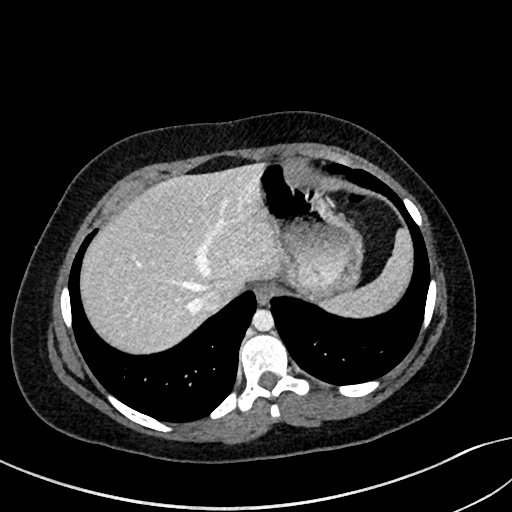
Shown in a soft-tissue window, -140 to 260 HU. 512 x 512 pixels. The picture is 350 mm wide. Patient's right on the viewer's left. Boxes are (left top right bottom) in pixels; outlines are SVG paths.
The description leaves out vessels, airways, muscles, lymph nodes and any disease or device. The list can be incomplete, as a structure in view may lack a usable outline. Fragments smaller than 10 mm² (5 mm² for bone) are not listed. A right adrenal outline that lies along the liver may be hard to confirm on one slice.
Transverse CT slice, girl aged 10, with contrast.
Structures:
[{"structure": "spinal canal", "location": ["(258 371 277 389)"]},
{"structure": "right lung", "location": ["outline M87 239L77 280L81 309L101 341L130 356H151L171 350L233 300L247 292L253 294L255 308L239 342L233 384L223 400L206 415L188 421L157 419L119 399L94 374L76 340L69 285L72 265Z"], "area": "about 55.3 cm² on this slice"},
{"structure": "left lung", "location": ["outline M331 165L362 170L374 176L401 201L419 229L429 267L423 318L409 350L382 375L341 385L325 381L297 363L276 326L273 299L300 300L348 320L375 318L395 308L405 296L414 273L415 252L410 228L394 202L375 189L355 183L346 173L330 170Z"], "area": "about 50.3 cm² on this slice"},
{"structure": "esophagus", "location": ["(255 285 271 304)"], "area": "about 1.2 cm² on this slice"},
{"structure": "liver", "location": ["outline M259 163L264 165L257 179L256 193L275 236L279 255L277 277L246 283L232 299L166 349L131 353L106 341L90 323L80 290L86 252L102 227L126 204L158 182Z"], "area": "about 120.3 cm² on this slice"},
{"structure": "spleen", "location": ["outline M401 227L407 230L410 238L412 272L407 286L394 305L381 313L360 318L333 313L318 304L322 300L360 290L374 282L384 271L393 253L396 233Z"], "area": "about 15.0 cm² on this slice"},
{"structure": "stomach", "location": ["outline M271 162H280L287 178L295 185L316 189L332 212L360 235V269L352 288L322 298H311L284 281L278 236L258 189L260 177Z"], "area": "about 39.2 cm² on this slice"},
{"structure": "large intestine", "location": ["(347 192 367 205)"]},
{"structure": "skeleton", "location": ["(60 288 70 325)", "outline M109 397H112L129 408L154 419L169 429L167 431H161L131 420L113 405Z", "outline M262 335L271 336L279 341L284 348L287 360L286 374L297 380H304L308 385L307 391L301 395L290 389H285L276 396L272 394V390L282 376L266 369L258 377L257 384L267 390L270 393L269 396H257L246 410H242L237 401L233 409L218 418H213L211 416L212 412L228 396L234 394L237 401L245 390L247 380L241 360V351L250 339Z", "(271 405 279 416)", "(340 382 377 396)", "outline M406 199L409 200L419 212L421 217L420 224H418L414 220L407 209L404 202V200Z", "(425 281 436 325)"]},
{"structure": "outer skin contour", "location": ["outline M290 110L328 114L356 124L380 138L423 179L451 218L469 261L475 291L473 351L454 392L425 417L365 443L292 457L257 458L235 463H186L157 459L81 441L47 424L28 404L16 380L10 330L14 305L32 253L74 177L107 147L139 132L182 124L227 122Z"]}]